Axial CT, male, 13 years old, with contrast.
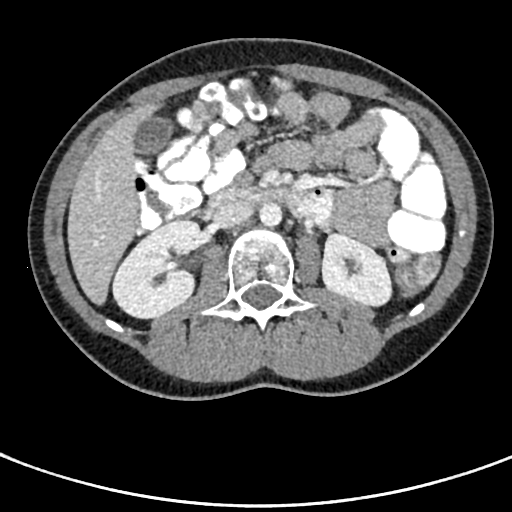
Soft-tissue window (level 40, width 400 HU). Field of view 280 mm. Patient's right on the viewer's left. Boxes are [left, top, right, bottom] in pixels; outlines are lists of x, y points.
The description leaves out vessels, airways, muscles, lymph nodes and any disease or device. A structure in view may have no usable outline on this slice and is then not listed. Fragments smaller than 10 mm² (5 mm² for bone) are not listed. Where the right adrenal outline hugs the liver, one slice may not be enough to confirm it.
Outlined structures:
- Liver: outline 157,102 162,103 156,110 138,118 131,133 135,233 115,266 105,302 96,304 83,291 70,258 68,215 74,183 88,154 117,120
- Right kidney: outline 177,220 193,220 201,231 195,249 176,259 179,266 194,277 193,291 184,302 162,315 150,319 134,317 126,313 114,298 112,285 116,272 122,261 146,236
- Gallbladder: [133, 117, 173, 154]
- Large intestine: outline 135,155 144,158 150,157 162,177 171,184 189,183 197,185 203,194 203,202 190,213 165,221 136,236 138,205 134,185 133,157; outline 251,71 282,76 294,82 294,87 281,93 275,100 275,105 281,114 258,121 245,117 213,136 204,123 194,116 187,102 209,82 219,81 227,85 230,79; [385, 245, 442, 298]
- Small intestine: outline 319,89 331,90 349,99 351,107 340,122 340,129 363,110 378,106 392,108 413,123 423,148 436,159 445,183 447,203 443,218 446,236 440,249 417,253 397,243 390,243 382,249 373,247 339,231 312,227 294,216 283,202 290,186 300,190 319,184 349,188 373,182 374,178 370,176 357,176 341,169 299,172 265,169 250,184 223,185 205,197 197,183 169,180 156,163 156,156 188,131 178,124 175,117 175,111 182,106 213,138 244,121 255,123 280,118 282,112 277,100 290,90 308,100 312,92
- Duodenum: outline 229,186 240,188 249,186 259,188 283,186 286,188 286,191 283,198 278,201 250,202 236,200 224,203 219,205 215,209 209,220 206,219 204,216 204,208 207,200 215,192
- Spinal canal: [246, 283, 276, 308]
- Left kidney: outline 332,233 342,234 372,249 384,260 392,287 392,295 387,302 377,306 369,305 326,287 321,273 322,261 326,239
- Bones: [106, 320, 122, 331]; outline 254,230 270,231 281,237 293,263 292,291 302,301 313,304 303,310 294,310 286,316 274,314 267,319 263,328 250,315 235,320 202,313 226,298 230,287 227,274 232,248 238,238 with a hole 259,282 270,282 283,294 269,307 260,311 240,297 248,287; [410, 304, 423, 315]
- Skin surface: outline 252,36 308,40 347,50 398,74 434,100 461,129 485,173 493,205 493,244 489,264 477,296 453,330 422,361 386,383 331,397 269,388 201,401 157,397 133,389 103,371 70,340 50,314 38,290 28,253 30,202 42,169 62,137 121,80 181,48 212,40